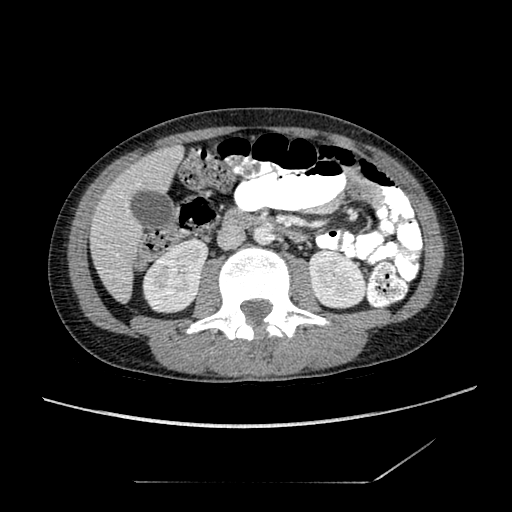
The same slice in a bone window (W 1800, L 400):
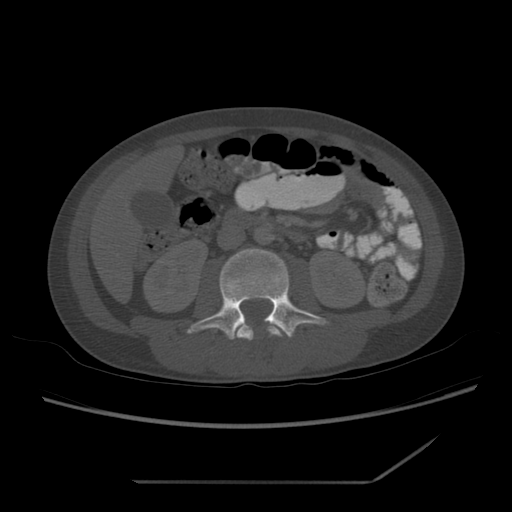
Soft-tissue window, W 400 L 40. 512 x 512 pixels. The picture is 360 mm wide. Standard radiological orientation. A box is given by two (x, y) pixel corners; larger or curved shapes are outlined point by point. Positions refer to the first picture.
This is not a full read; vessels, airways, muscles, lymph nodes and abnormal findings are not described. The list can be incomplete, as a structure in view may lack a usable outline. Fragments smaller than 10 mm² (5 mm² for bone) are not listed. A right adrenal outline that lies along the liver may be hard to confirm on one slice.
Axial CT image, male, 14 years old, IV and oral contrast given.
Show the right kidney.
Outline (191, 238) (201, 241) (207, 247) (195, 297) (183, 309) (172, 312) (156, 311) (144, 296) (144, 276) (159, 256); area 16.8 cm².
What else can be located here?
Liver: outline (176, 144) (183, 148) (183, 156) (167, 190) (137, 189) (129, 198) (129, 211) (142, 232) (132, 265) (130, 296) (124, 303) (110, 293) (94, 265) (89, 239) (92, 220) (103, 194) (124, 170) (150, 152); area 30.9 cm²
Gallbladder: outline (141, 190) (152, 190) (159, 192) (164, 194) (171, 201) (173, 215) (167, 225) (160, 228) (149, 228) (141, 224) (136, 219) (130, 208) (130, 202) (133, 195); area 6.7 cm²
Duodenum: outline (231, 207) (239, 208) (241, 210) (257, 216) (270, 218) (283, 227) (306, 236) (307, 239) (304, 242) (296, 241) (285, 237) (264, 225) (255, 225) (250, 227) (243, 227) (238, 225) (222, 226) (222, 217) (225, 212); area 5.2 cm²
Small bowel: outline (268, 132) (347, 148) (390, 176) (406, 195) (419, 224) (422, 246) (416, 275) (407, 280) (388, 258) (366, 265) (337, 249) (321, 248) (315, 244) (315, 236) (324, 230) (342, 228) (359, 234) (377, 230) (378, 219) (371, 206) (363, 200) (348, 199) (322, 215) (270, 207) (254, 210) (241, 207) (234, 193) (242, 178) (218, 155) (216, 145) (230, 136); area 74.3 cm²
Large bowel: outline (198, 147) (210, 150) (239, 177) (226, 193) (213, 193) (209, 196) (220, 210) (217, 224) (207, 237) (184, 238) (139, 268) (137, 253) (144, 233) (168, 227) (174, 219) (177, 203) (183, 196) (192, 192) (180, 180) (178, 171) (184, 157); outline (382, 261) (391, 262) (399, 277) (407, 282) (408, 286) (404, 296) (399, 300) (384, 307) (374, 307) (368, 301) (367, 287) (374, 267); area 30.7 cm²
Left kidney: outline (319, 251) (337, 252) (355, 264) (365, 282) (365, 293) (360, 301) (350, 307) (336, 309) (325, 306) (316, 297) (310, 278) (309, 261); area 12.8 cm²
Bone: outline (247, 248) (266, 250) (277, 255) (287, 269) (290, 302) (299, 309) (325, 319) (326, 323) (299, 324) (290, 337) (283, 331) (280, 336) (271, 335) (267, 330) (270, 324) (264, 319) (271, 312) (273, 304) (268, 299) (253, 297) (244, 300) (239, 306) (246, 324) (253, 331) (250, 340) (238, 337) (230, 339) (221, 329) (214, 327) (188, 333) (192, 324) (220, 310) (223, 303) (219, 286) (222, 267) (230, 257)
Body surface (skin): outline (226, 108) (295, 108) (346, 120) (397, 147) (433, 181) (447, 202) (459, 231) (463, 276) (449, 317) (425, 344) (399, 359) (324, 377) (204, 383) (118, 369) (94, 357) (70, 334) (50, 292) (48, 254) (56, 220) (73, 187) (97, 160) (135, 134) (173, 118)